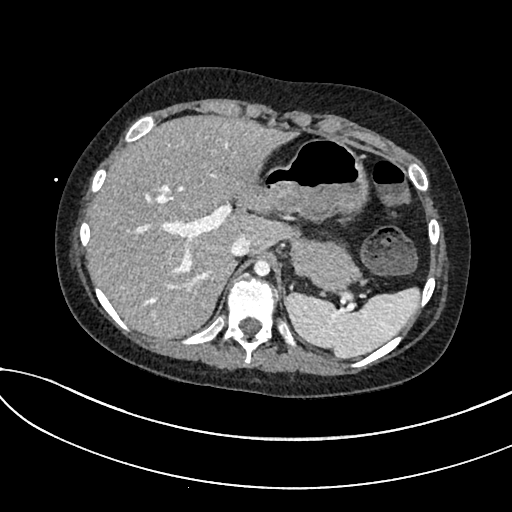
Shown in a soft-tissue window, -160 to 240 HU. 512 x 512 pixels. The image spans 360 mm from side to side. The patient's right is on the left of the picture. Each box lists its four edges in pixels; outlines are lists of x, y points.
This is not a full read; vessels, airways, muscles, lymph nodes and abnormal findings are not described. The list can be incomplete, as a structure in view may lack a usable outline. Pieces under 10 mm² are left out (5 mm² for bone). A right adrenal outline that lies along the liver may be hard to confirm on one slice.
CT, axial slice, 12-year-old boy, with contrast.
Anatomy:
| Label | Position |
|---|---|
| Vertebral canal | outline (247, 317) (255, 318) (260, 324) (259, 330) (252, 335) (246, 334) (240, 328) (241, 322) |
| Liver | outline (196, 116) (248, 120) (271, 130) (299, 132) (270, 152) (261, 165) (258, 188) (273, 213) (246, 210) (261, 218) (295, 226) (299, 237) (280, 239) (249, 256) (253, 240) (246, 234) (237, 236) (229, 246) (235, 265) (208, 318) (181, 337) (158, 337) (131, 328) (93, 281) (87, 257) (91, 238) (88, 215) (110, 167) (128, 145) (170, 120) |
| Spleen | outline (409, 287) (419, 289) (420, 301) (401, 329) (375, 349) (347, 359) (339, 359) (329, 349) (314, 345) (299, 335) (286, 309) (286, 299) (292, 292) (320, 298) (344, 312) (358, 312) (375, 295) (392, 295) |
| Stomach | outline (315, 138) (336, 140) (360, 158) (368, 181) (368, 198) (360, 213) (333, 215) (318, 224) (294, 213) (275, 209) (265, 197) (261, 187) (265, 172) (286, 165) (303, 142) |
| Pancreas | outline (301, 236) (313, 239) (331, 237) (340, 240) (347, 247) (357, 264) (358, 279) (351, 285) (328, 291) (308, 277) (299, 275) (292, 262) (289, 243) |
| Large bowel | outline (385, 224) (398, 226) (414, 241) (418, 257) (418, 266) (414, 272) (403, 276) (379, 276) (369, 272) (363, 265) (360, 256) (362, 242) (371, 232); outline (377, 159) (387, 159) (404, 171) (413, 198) (412, 206) (401, 218) (395, 221) (385, 220) (381, 216) (384, 206) (376, 197) (371, 179) (372, 165) |
| Left adrenal | left=283, top=283, right=285, bottom=303 |
| Bone | left=80, top=223, right=90, bottom=245; outline (100, 170) (103, 170) (106, 175) (100, 188) (94, 191) (92, 189) (92, 182) (96, 173); outline (96, 289) (100, 290) (106, 297) (126, 328) (122, 327) (104, 308) (98, 299); outline (147, 117) (151, 118) (152, 120) (153, 125) (151, 128) (138, 138) (129, 141) (126, 137) (130, 129) (135, 123); outline (216, 320) (217, 322) (213, 327) (221, 327) (212, 338) (200, 343) (184, 342) (192, 336) (207, 329); outline (252, 279) (266, 284) (269, 287) (273, 303) (270, 314) (270, 337) (258, 344) (250, 352) (249, 362) (247, 362) (245, 360) (247, 355) (246, 349) (233, 336) (227, 338) (225, 335) (229, 327) (230, 306) (228, 303) (232, 288) (237, 282) (249, 282) with a hole (247, 315) (254, 316) (262, 323) (262, 328) (256, 334) (256, 342) (247, 343) (240, 339) (243, 334) (237, 325) (239, 321); left=280, top=324, right=293, bottom=344; outline (397, 337) (400, 339) (398, 343) (394, 348) (387, 353) (364, 365) (353, 365) (360, 362); outline (412, 164) (415, 164) (424, 173) (427, 180) (427, 187) (425, 189) (420, 189) (417, 187) (411, 179) (409, 175) (409, 168); outline (430, 278) (432, 278) (434, 281) (434, 287) (431, 295) (427, 301) (422, 305) (422, 294) (424, 287); outline (432, 220) (435, 220) (437, 222) (439, 228) (439, 235) (435, 243) (431, 241) (428, 229) (429, 224) |
| Body surface (skin) | outline (202, 66) (233, 68) (288, 82) (328, 82) (365, 88) (399, 102) (430, 131) (463, 201) (469, 227) (470, 256) (465, 296) (453, 335) (440, 357) (422, 373) (399, 385) (367, 393) (320, 399) (281, 399) (247, 391) (181, 383) (150, 373) (109, 351) (76, 320) (60, 286) (54, 245) (64, 184) (92, 139) (137, 92) (167, 74) |